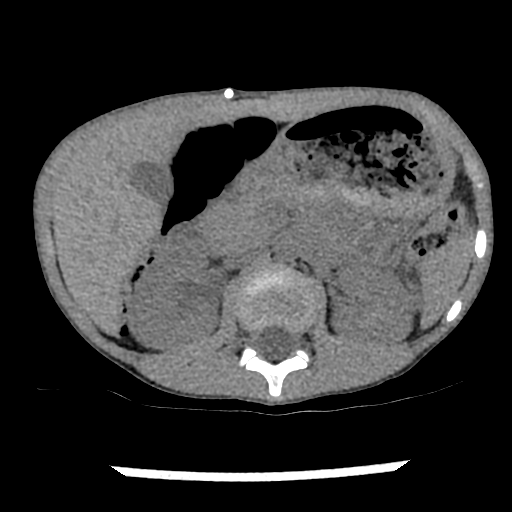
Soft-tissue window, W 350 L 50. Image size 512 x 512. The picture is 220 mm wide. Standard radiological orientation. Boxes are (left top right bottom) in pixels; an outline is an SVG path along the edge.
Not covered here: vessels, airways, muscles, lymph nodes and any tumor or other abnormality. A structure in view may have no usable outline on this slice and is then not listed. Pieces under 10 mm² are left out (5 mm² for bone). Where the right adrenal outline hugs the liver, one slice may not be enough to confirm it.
Axial CT image, boy, 6 years old.
Outlined structures:
Vertebral canal at outline M268 326H281L287 329L291 334L293 347L292 350L284 357L279 359H269L262 355L255 348V335L259 330Z. Liver: outline M244 101L318 102L321 106L305 115L288 119L254 113L224 121L197 123L183 133L166 160L141 158L127 166L126 180L130 189L155 204L160 210V219L147 248L123 273L118 292L119 330L117 333L105 330L80 307L62 271L52 214V188L61 169L87 139L118 122L177 108Z. Gallbladder: outline M142 160H156L165 166L171 181V191L166 202L158 203L153 201L138 193L131 187L128 180V170L134 163Z. Spleen: outline M466 224L473 228L474 245L465 280L439 319L432 326L420 329L424 299L416 266L440 249Z. Stomach: outline M360 103L388 104L408 110L435 127L453 148L456 170L451 188L445 201L428 216L420 221L393 219L332 195L294 205L274 206L236 192L234 188L240 172L260 159L290 124L312 114Z. Pancreas: outline M234 201H253L261 206L267 221V238L265 243L257 249L236 251L225 256L214 255L212 252V237L203 227L204 217L213 207Z. The duodenum is at (189 230 211 253). Small bowel: outline M327 197L380 218L415 223L401 248L403 264L413 269V276L401 278L384 265L349 262L336 277L319 278L297 247L268 245L270 225L265 206L290 208Z. Large bowel at outline M254 115L274 119L277 135L261 155L238 171L232 185L236 196L212 205L201 217V226L190 230L188 242L192 250L167 255L136 278L127 310L131 335L120 339V296L124 276L150 247L172 196L173 180L168 160L193 127Z; outline M450 199H459L465 203L467 218L442 245L409 267L404 258V247L408 238L423 221Z; (406 278 422 313). Right kidney at outline M184 254L208 259L209 270L220 287L217 324L210 333L189 343L154 349L139 341L132 331V291L139 277L153 265L169 256Z. The left kidney is at outline M351 264L386 268L405 286L414 307L412 324L405 337L391 342L361 341L339 333L332 326L331 315L338 278L343 269Z. The bone is at outline M246 349L253 350L255 352V355L259 359L273 366L296 356L298 351H302L307 356V365L304 368L288 372L281 383L279 395L274 396L269 392L268 381L261 373L255 370H249L246 368L245 364H241V359Z; (447 301 460 320); (474 183 482 187); (475 231 486 257). Body surface (skin): outline M322 86L405 90L424 96L457 123L477 151L491 190L493 247L487 274L463 318L404 373L368 389L293 405L208 401L172 395L141 381L97 351L72 326L54 300L36 249L32 219L34 188L46 159L56 145L75 128L101 114L166 94L218 88L279 91Z.